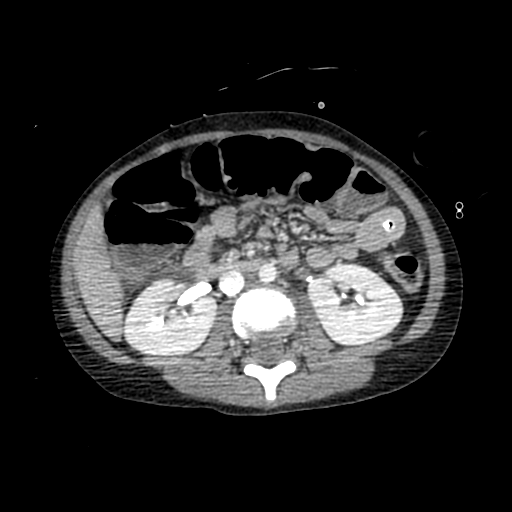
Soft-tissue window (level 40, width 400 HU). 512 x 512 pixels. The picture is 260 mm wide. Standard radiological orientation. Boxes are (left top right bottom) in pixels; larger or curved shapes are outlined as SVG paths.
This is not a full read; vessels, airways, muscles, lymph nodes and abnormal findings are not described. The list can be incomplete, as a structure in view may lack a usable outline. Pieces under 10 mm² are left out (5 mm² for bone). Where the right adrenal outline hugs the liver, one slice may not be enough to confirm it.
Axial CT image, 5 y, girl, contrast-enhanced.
On this slice:
[{"structure": "liver", "location": ["outline M92 210L95 211L101 249L120 295V327L116 341L105 335L92 318L82 297L74 270L76 244Z"]},
{"structure": "small intestine", "location": ["outline M226 205L236 208L237 229L232 235L215 242L211 258L216 261H248L283 250L327 244L330 234L305 217L306 206L337 221L364 220L393 206L405 216L406 228L396 239L381 247L324 265L285 266L266 262L253 270H230L210 275L186 271L182 266L184 255L209 216Z"]},
{"structure": "large intestine", "location": ["outline M241 132L288 134L343 150L386 181L390 188L389 197L377 211L354 219L335 218L309 203L282 195L216 203L208 210L187 250L128 292L114 274L99 221V209L113 178L131 164L177 146Z", "(385 251 422 293)"]},
{"structure": "right kidney", "location": ["outline M163 278L185 284L172 303L175 307L187 306L205 294L215 300L216 312L211 328L203 343L189 353H147L135 348L124 336L126 316L136 296L150 283Z"]},
{"structure": "left kidney", "location": ["outline M346 264H358L374 272L396 292L401 301V319L393 330L379 339L366 343L339 344L327 334L318 319L308 292V283L327 270Z"]},
{"structure": "bones", "location": ["(232 289 293 337)", "outline M287 360L294 363L295 369L292 372L286 374L275 386V397L272 400L266 398V391L262 383L256 377L248 375L244 371L246 365L250 363L255 364L257 366H261L266 369H272L283 361Z"]},
{"structure": "skin surface", "location": ["outline M250 110L299 112L340 126L406 172L431 199L447 223L461 265L463 293L459 319L439 360L408 385L384 395L334 407L273 415H230L210 409L168 407L119 397L101 387L66 348L52 313L48 276L56 237L80 195L107 168L163 130L201 116Z"]}]